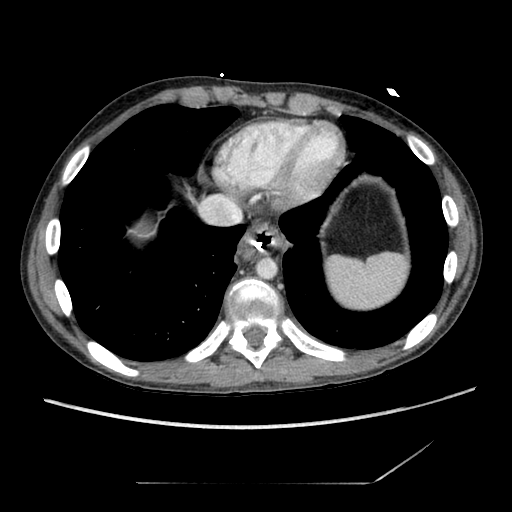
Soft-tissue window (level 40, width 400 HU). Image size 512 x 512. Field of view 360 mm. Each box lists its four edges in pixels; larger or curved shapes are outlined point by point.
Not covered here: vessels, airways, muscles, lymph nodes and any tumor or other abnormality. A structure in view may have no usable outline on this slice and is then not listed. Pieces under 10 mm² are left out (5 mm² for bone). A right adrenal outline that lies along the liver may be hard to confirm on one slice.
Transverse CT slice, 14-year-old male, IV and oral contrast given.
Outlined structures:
| Organ or tissue | Where |
|---|---|
| Right lung | outline (163, 104) (195, 110) (228, 106) (237, 111) (237, 116) (203, 148) (191, 173) (161, 173) (165, 189) (123, 217) (123, 233) (119, 241) (129, 263) (127, 275) (132, 276) (142, 265) (160, 239) (169, 212) (175, 208) (202, 226) (229, 228) (240, 224) (244, 231) (233, 252) (235, 270) (225, 286) (217, 316) (207, 334) (178, 355) (142, 361) (115, 353) (80, 326) (58, 262) (62, 237) (60, 211) (70, 183) (98, 145) (133, 116) |
| Liver | left=126, top=212, right=159, bottom=247 |
| Heart | outline (268, 118) (296, 122) (324, 120) (331, 122) (343, 136) (343, 160) (326, 188) (318, 196) (291, 209) (278, 209) (261, 198) (234, 197) (209, 179) (220, 147) (245, 126) |
| Esophagus | left=238, top=221, right=285, bottom=262 |
| Spinal canal | left=245, top=327, right=264, bottom=345 |
| Left lung | outline (344, 116) (359, 118) (390, 132) (429, 169) (439, 191) (441, 213) (447, 229) (441, 292) (435, 304) (396, 339) (365, 348) (343, 347) (313, 335) (298, 320) (288, 302) (282, 266) (284, 255) (289, 250) (293, 251) (296, 243) (281, 229) (281, 216) (318, 199) (348, 165) (358, 164) (341, 119) with a hole (362, 167) (383, 175) (396, 186) (410, 230) (414, 267) (406, 289) (397, 300) (375, 312) (352, 314) (339, 309) (327, 295) (321, 279) (317, 243) (311, 237) (321, 222) (327, 202) |
| Spleen | outline (390, 251) (407, 253) (409, 262) (405, 282) (394, 297) (370, 309) (345, 307) (334, 298) (325, 272) (325, 262) (329, 257) (337, 254) (364, 260) |
| Bones | left=45, top=220, right=59, bottom=253; left=55, top=280, right=71, bottom=314; outline (86, 147) (88, 150) (85, 161) (75, 175) (68, 182) (64, 182) (62, 180) (64, 169) (70, 160) (79, 151); outline (90, 342) (94, 342) (100, 345) (114, 355) (123, 365) (127, 368) (135, 370) (137, 373) (135, 375) (127, 375) (109, 368) (99, 362) (92, 356) (88, 349) (88, 343); outline (222, 322) (229, 328) (217, 347) (209, 355) (200, 360) (195, 362) (189, 361) (186, 358) (188, 354) (201, 345); outline (252, 317) (260, 317) (262, 319) (274, 320) (276, 331) (280, 337) (280, 339) (268, 352) (258, 368) (241, 352) (234, 349) (229, 342) (235, 330) (235, 322) (240, 320) (247, 321) (248, 318) with a hole (252, 322) (257, 322) (268, 328) (267, 335) (263, 339) (265, 347) (255, 352) (246, 348) (247, 341) (242, 335) (241, 331) (241, 329) (244, 326); left=233, top=279, right=276, bottom=303; outline (287, 319) (301, 332) (313, 340) (341, 351) (343, 354) (343, 359) (340, 361) (325, 360) (323, 358) (308, 354) (299, 349) (285, 333) (282, 327) (282, 323); outline (432, 314) (436, 317) (436, 321) (430, 332) (417, 343) (405, 348) (406, 340) (409, 333) (422, 320); outline (413, 138) (422, 142) (429, 149) (433, 156) (433, 161) (431, 163) (426, 163) (414, 153) (409, 142) (409, 139); left=442, top=196, right=458, bottom=225; left=444, top=252, right=457, bottom=282 |
| Skin surface | outline (181, 76) (219, 76) (251, 83) (303, 82) (351, 90) (385, 102) (444, 149) (465, 177) (477, 202) (483, 250) (477, 279) (463, 309) (431, 348) (402, 367) (357, 383) (266, 395) (182, 395) (127, 387) (105, 379) (74, 360) (48, 336) (28, 303) (20, 274) (26, 226) (46, 177) (72, 139) (107, 104) (144, 84) |